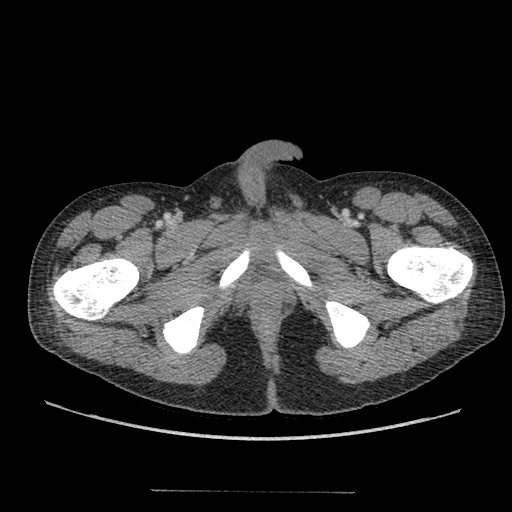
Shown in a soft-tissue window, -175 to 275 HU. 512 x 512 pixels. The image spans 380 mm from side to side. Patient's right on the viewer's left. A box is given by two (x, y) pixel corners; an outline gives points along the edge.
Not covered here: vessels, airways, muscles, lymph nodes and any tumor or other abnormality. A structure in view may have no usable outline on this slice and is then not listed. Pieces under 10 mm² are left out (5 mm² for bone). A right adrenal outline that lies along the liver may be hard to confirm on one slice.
Axial CT image, 15 y, male, IV and oral contrast given.
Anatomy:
[{"structure": "rectum", "location": ["outline (265, 300) (276, 301) (278, 303) (279, 308) (277, 319) (270, 327) (262, 327) (259, 325) (255, 320) (253, 314) (255, 306) (259, 302)"]},
{"structure": "upper right femur", "location": ["outline (113, 258) (129, 260) (135, 266) (138, 272) (136, 285) (112, 304) (98, 319) (84, 319) (66, 311) (54, 295) (54, 285) (59, 277) (68, 270)"]},
{"structure": "upper left femur", "location": ["outline (442, 247) (465, 255) (472, 264) (471, 273) (465, 285) (448, 299) (429, 303) (386, 273) (391, 255) (401, 248)"]},
{"structure": "remaining bones", "location": ["outline (198, 306) (203, 309) (203, 315) (200, 322) (196, 344) (188, 352) (179, 353) (174, 350) (166, 341) (163, 334) (164, 325) (189, 309)", "outline (245, 250) (247, 250) (249, 253) (246, 268) (230, 284) (225, 287) (222, 287) (220, 285) (220, 280) (224, 271)", "outline (278, 251) (283, 252) (297, 262) (306, 271) (311, 283) (310, 286) (301, 284) (296, 281) (282, 268) (277, 255)", "outline (329, 301) (336, 301) (351, 308) (365, 316) (369, 322) (369, 326) (363, 338) (354, 346) (345, 347) (336, 339) (326, 307) (326, 303)"]},
{"structure": "body surface (skin)", "location": ["outline (266, 140) (279, 140) (292, 146) (297, 164) (316, 178) (332, 178) (352, 172) (402, 172) (424, 178) (455, 197) (483, 230) (497, 264) (504, 302) (497, 334) (441, 375) (398, 399) (330, 417) (286, 413) (235, 417) (170, 407) (124, 391) (78, 369) (39, 344) (28, 319) (30, 268) (42, 235) (66, 206) (87, 192) (114, 184) (152, 182) (183, 186)"]}]